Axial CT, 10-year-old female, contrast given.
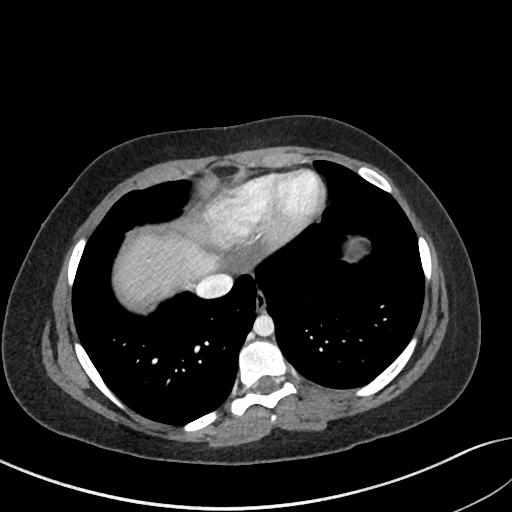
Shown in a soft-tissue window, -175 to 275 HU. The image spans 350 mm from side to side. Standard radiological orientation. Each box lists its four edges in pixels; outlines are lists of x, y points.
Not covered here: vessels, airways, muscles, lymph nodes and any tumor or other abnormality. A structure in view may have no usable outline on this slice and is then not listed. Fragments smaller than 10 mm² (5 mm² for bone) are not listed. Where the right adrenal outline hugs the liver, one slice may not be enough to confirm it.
On this slice:
The right lung is at outline (180, 180) (185, 181) (188, 187) (185, 202) (176, 215) (158, 221) (146, 219) (123, 232) (109, 268) (113, 299) (122, 310) (145, 320) (179, 294) (188, 292) (202, 300) (217, 300) (223, 298) (240, 277) (248, 276) (255, 283) (255, 316) (237, 352) (237, 370) (227, 396) (214, 409) (186, 423) (165, 423) (135, 411) (108, 386) (78, 336) (72, 310) (72, 289) (84, 249) (110, 209) (133, 190) with a hole (197, 343) (202, 347) (195, 354) (193, 347) with a hole (153, 357) (158, 359) (154, 366) (149, 362). Liver: outline (151, 230) (168, 230) (192, 238) (214, 251) (223, 263) (212, 273) (166, 295) (150, 310) (141, 310) (123, 297) (116, 277) (128, 242) (137, 234). Heart at outline (302, 168) (313, 171) (321, 180) (324, 187) (322, 206) (308, 224) (270, 251) (229, 253) (186, 229) (194, 209) (215, 192). The spinal canal is at left=255, top=376, right=275, bottom=394. The left lung is at outline (318, 160) (338, 164) (354, 172) (397, 203) (413, 229) (423, 273) (421, 310) (409, 340) (384, 369) (356, 387) (329, 387) (317, 383) (303, 375) (286, 358) (276, 338) (276, 324) (268, 312) (266, 296) (256, 283) (257, 272) (262, 266) (277, 258) (278, 253) (283, 254) (293, 248) (309, 230) (322, 223) (323, 214) (332, 201) (328, 194) (328, 181) (316, 168) with a hole (360, 230) (374, 239) (373, 254) (362, 266) (348, 266) (333, 260) (335, 246) (342, 235). The esophagus is at left=257, top=291, right=265, bottom=312. Bones at outline (81, 240) (83, 240) (84, 242) (83, 248) (79, 261) (77, 263) (73, 280) (70, 283) (68, 281) (68, 264) (74, 248); outline (76, 344) (78, 344) (84, 350) (102, 382) (108, 391) (120, 404) (120, 406) (109, 398) (86, 373) (76, 354); outline (211, 413) (215, 414) (215, 418) (204, 427) (193, 431) (188, 431) (185, 428) (189, 423); outline (287, 382) (293, 385) (295, 388) (295, 392) (281, 397) (273, 407) (267, 407) (260, 403) (253, 403) (249, 405) (241, 415) (235, 414) (232, 411) (232, 403) (235, 400) (241, 399) (249, 393) (268, 395) (281, 389); left=240, top=342, right=285, bottom=387; outline (413, 340) (415, 341) (415, 344) (411, 354) (402, 368) (383, 387) (377, 391) (369, 395) (359, 395) (358, 392) (372, 382) (392, 364); outline (361, 168) (367, 168) (381, 176) (388, 183) (390, 190) (388, 191) (383, 189) (363, 177) (359, 173) (359, 170); left=419, top=238, right=431, bottom=277. Skin surface: outline (296, 114) (338, 120) (381, 142) (420, 177) (451, 219) (473, 270) (481, 322) (477, 361) (459, 396) (443, 411) (419, 425) (341, 453) (242, 466) (161, 461) (128, 455) (61, 435) (32, 418) (14, 397) (1, 371) (1, 321) (16, 276) (36, 234) (83, 170) (111, 148) (141, 136) (173, 130) (233, 126).